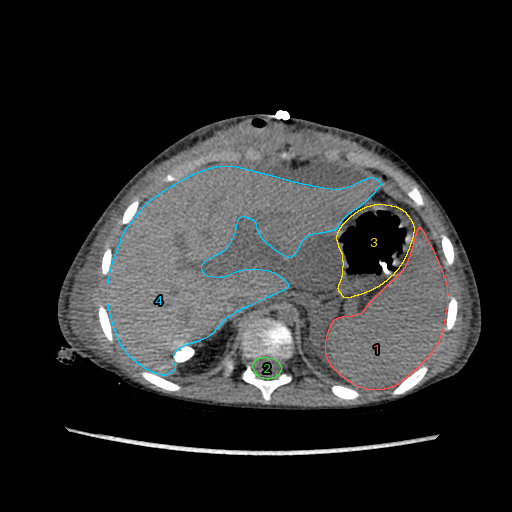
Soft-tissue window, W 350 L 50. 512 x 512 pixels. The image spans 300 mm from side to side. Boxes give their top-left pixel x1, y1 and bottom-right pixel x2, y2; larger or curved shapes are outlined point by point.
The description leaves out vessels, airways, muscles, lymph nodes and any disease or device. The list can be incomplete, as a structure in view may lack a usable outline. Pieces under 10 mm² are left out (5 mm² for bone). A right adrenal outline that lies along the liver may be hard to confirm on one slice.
Transverse CT slice, girl, 8 years old.
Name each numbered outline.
1: spleen
2: spinal canal
3: stomach
4: liver
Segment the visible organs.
- Spinal canal: x1=252 y1=357 x2=281 y2=379
- Liver: outline [216, 166, 236, 166, 332, 189, 344, 188, 370, 177, 376, 178, 380, 185, 336, 229, 308, 235, 291, 257, 268, 245, 253, 220, 240, 217, 227, 248, 206, 260, 201, 265, 202, 271, 208, 276, 221, 277, 243, 269, 268, 270, 283, 278, 288, 287, 230, 315, 209, 336, 182, 346, 173, 356, 175, 368, 170, 373, 157, 374, 132, 359, 118, 341, 107, 304, 110, 267, 124, 230, 149, 200, 184, 178]; 94.8 cm²
- Spleen: outline [419, 226, 435, 253, 447, 285, 447, 308, 439, 341, 430, 355, 398, 384, 384, 389, 359, 387, 330, 365, 324, 347, 328, 329, 334, 319, 360, 313, 403, 269]; 37.7 cm²
- Stomach: outline [374, 204, 396, 206, 405, 211, 414, 226, 413, 237, 403, 262, 393, 275, 369, 291, 343, 297, 337, 288, 343, 262, 336, 235, 351, 215]; 18.4 cm²
- Left adrenal gland: x1=302 y1=336 x2=315 y2=357
- Bones: x1=99 y1=308 x2=111 y2=339; x1=102 y1=250 x2=111 y2=273; x1=123 y1=202 x2=137 y2=223; outline [144, 373, 156, 375, 175, 384, 178, 388, 174, 390, 168, 390, 157, 386, 146, 379, 143, 375]; outline [248, 368, 251, 370, 256, 379, 271, 381, 277, 380, 282, 375, 285, 375, 289, 377, 290, 380, 286, 383, 277, 386, 269, 394, 269, 398, 266, 399, 260, 388, 246, 381, 243, 378, 244, 373]; x1=269 y1=327 x2=289 y2=343; x1=332 y1=386 x2=357 y2=399; outline [421, 368, 425, 368, 426, 371, 422, 378, 416, 384, 401, 393, 394, 392, 406, 379]; x1=409 y1=188 x2=422 y2=203; x1=442 y1=237 x2=453 y2=263; x1=447 y1=299 x2=457 y2=328
- Skin surface: outline [270, 114, 282, 120, 294, 116, 366, 136, 394, 152, 433, 193, 463, 245, 481, 306, 479, 337, 469, 358, 454, 375, 397, 401, 361, 409, 232, 409, 187, 403, 141, 391, 107, 369, 80, 359, 62, 336, 58, 299, 68, 269, 92, 227, 126, 183, 163, 150, 203, 126, 236, 116, 262, 117]